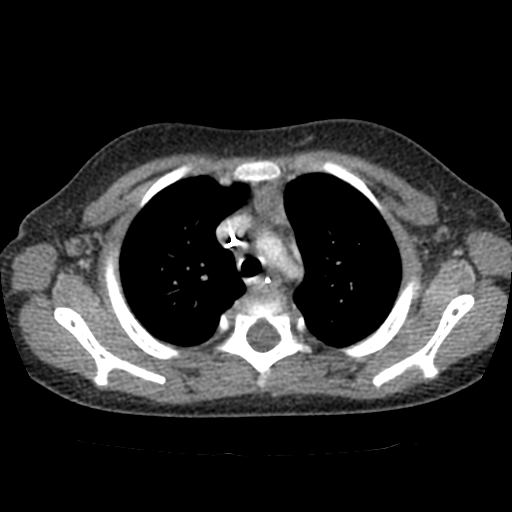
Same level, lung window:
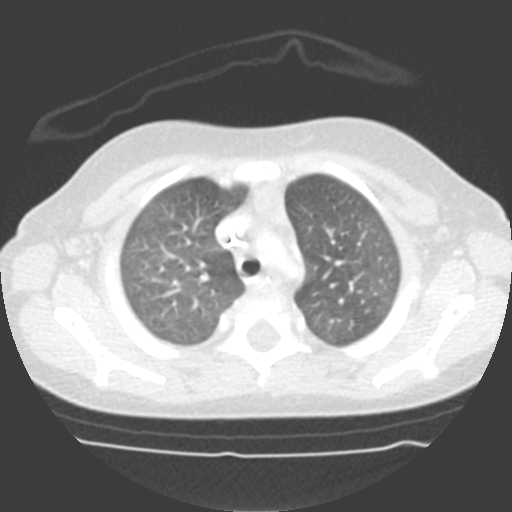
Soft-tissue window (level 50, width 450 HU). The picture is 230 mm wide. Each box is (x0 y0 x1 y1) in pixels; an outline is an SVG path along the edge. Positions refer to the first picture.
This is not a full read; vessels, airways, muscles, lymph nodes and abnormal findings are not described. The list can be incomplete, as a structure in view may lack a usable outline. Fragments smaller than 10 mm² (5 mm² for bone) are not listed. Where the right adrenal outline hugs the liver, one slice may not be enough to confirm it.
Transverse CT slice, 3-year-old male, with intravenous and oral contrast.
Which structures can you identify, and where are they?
[{"structure": "spinal canal", "location": ["(249 322 275 349)"]},
{"structure": "right lung", "location": ["outline M197 177L208 178L226 189L239 185L246 188L242 202L225 215L214 230L218 246L233 258L243 290L220 313L208 337L197 343L182 344L159 337L136 314L124 288L121 255L128 232L144 208L170 186Z"], "area": "30.1 cm²"},
{"structure": "left lung", "location": ["outline M315 174L333 178L361 195L381 220L396 254V266L379 277L371 290L383 303L381 320L361 337L344 344L333 343L316 334L296 300V294L306 280L307 267L287 209V195L291 184Z"], "area": "25.7 cm²"},
{"structure": "thymus", "location": ["(252 185 281 227)"], "area": "1.8 cm²"},
{"structure": "esophagus", "location": ["(258 272 280 292)"]},
{"structure": "bones", "location": ["outline M58 307L72 309L79 314L98 343L112 355L162 376L165 379L164 382L159 383L147 380L124 369L115 367L107 373V382L103 385L98 384L94 379L98 371L95 360L75 336L56 320L54 312Z", "outline M110 261L119 293L129 312L150 336L160 344L174 350L177 353L176 355H172L168 358H159L147 353L133 341L122 327L113 310L106 281V269Z", "outline M183 167L187 169L179 178L158 190L143 204H141L144 195L153 184L167 174Z", "(220 318 226 330)", "outline M272 302L277 303L279 308L274 314L278 316L285 314L289 318V330L292 338L298 344L306 345L308 350L303 351L299 349L292 354L278 359L262 374L240 355L225 351L221 347L232 336L238 314L248 315L249 308L255 303L265 304Z with a hole M259 317H265L281 336V341L275 347L263 353L253 350L245 337L247 329Z", "(235 162 279 180)", "(298 318 303 328)", "outline M326 163L335 164L361 180L379 206L376 205L362 191L350 182L326 170L323 167Z", "outline M412 282L414 289L406 316L403 323L391 339L380 349L368 354L358 357L350 355L346 351L370 338L380 328L391 313L403 291Z", "outline M464 294L470 295L474 299V303L454 324L438 346L432 361L437 372L431 377H426L423 370L414 364L377 386L373 382L375 376L386 368L420 350L430 340L438 328L443 312L448 304L454 298Z"]},
{"structure": "skin surface", "location": ["outline M336 118L374 122L410 138L489 197L510 219V304L490 356L471 384L434 401L370 413L162 417L87 407L50 391L32 376L1 303V245L13 236L36 207L59 190L95 153L131 130L156 123L184 122L254 129Z"]}]